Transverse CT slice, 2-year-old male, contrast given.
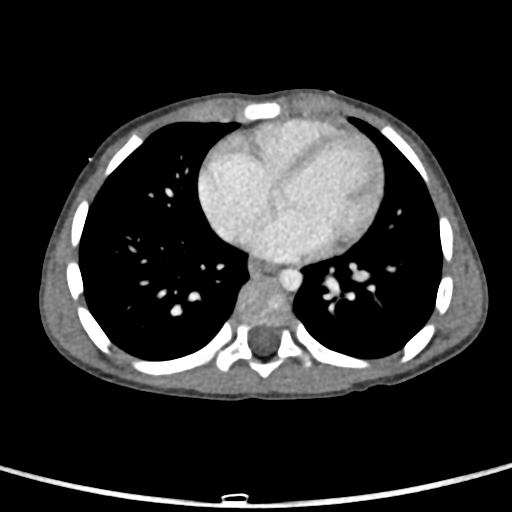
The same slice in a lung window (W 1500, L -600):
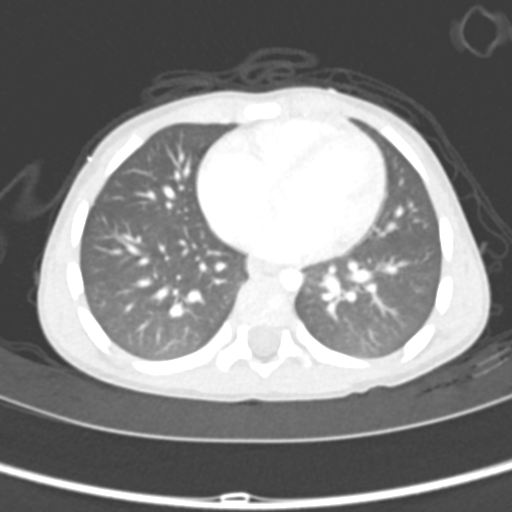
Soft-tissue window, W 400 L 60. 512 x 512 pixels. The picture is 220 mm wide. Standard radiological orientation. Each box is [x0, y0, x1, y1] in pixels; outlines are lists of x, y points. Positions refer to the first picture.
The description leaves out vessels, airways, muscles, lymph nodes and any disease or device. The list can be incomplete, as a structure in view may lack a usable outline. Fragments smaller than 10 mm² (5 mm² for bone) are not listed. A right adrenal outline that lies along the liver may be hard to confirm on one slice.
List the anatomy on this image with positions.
[{"structure": "spinal canal", "location": ["[250, 327, 278, 354]"]},
{"structure": "right lung", "location": ["outline 182,122 235,125 203,157 197,170 196,191 210,229 220,240 245,255 247,278 240,285 227,318 204,345 170,359 146,359 117,345 92,314 80,270 80,242 88,212 108,177 155,132 with a hole 193,289 200,293 201,299 189,303 185,298 with a hole 177,301 183,305 184,312 181,316 172,317 169,309"]},
{"structure": "left lung", "location": ["outline 355,121 376,130 419,175 437,218 441,249 439,281 428,317 399,348 377,357 351,355 328,347 307,329 294,308 294,301 306,278 304,270 322,263 327,265 318,284 323,289 320,297 334,319 337,318 338,303 343,300 353,302 360,285 382,311 386,308 376,293 377,286 369,269 350,259 346,277 355,285 348,289 336,275 337,268 333,263 373,230 379,231 375,222 386,197 386,166 382,152 with a hole 390,261 403,263 394,274 376,268"]},
{"structure": "heart", "location": ["outline 306,116 338,118 373,144 382,165 381,194 368,225 344,250 305,263 281,263 230,243 214,229 200,201 199,177 209,152 233,132 271,120"]},
{"structure": "esophagus", "location": ["[258, 260, 280, 275]"]},
{"structure": "bones", "location": ["[67, 263, 82, 298]", "[71, 201, 87, 245]", "outline 79,308 85,309 91,315 108,339 109,343 106,346 106,352 99,348 88,335 80,321 78,314", "outline 134,135 138,137 141,140 141,142 109,173 106,173 106,170 112,158", "outline 226,323 229,325 231,330 230,338 216,350 207,361 199,365 168,374 146,373 139,370 134,365 137,362 163,362 174,360 193,354 205,347 219,333", "outline 243,325 248,328 246,334 247,346 249,348 251,355 248,359 238,358 234,360 226,370 222,370 218,367 216,363 218,355 220,352 225,350 236,340 237,330 240,326", "[245, 103, 279, 119]", "outline 284,331 287,331 289,333 292,342 300,350 300,353 297,355 289,355 284,357 281,362 264,377 255,370 250,365 250,363 269,364 279,360 281,358 278,355 278,350 281,344 281,339", "outline 299,324 301,324 306,332 323,347 333,352 360,360 364,362 366,365 363,367 345,367 318,360 298,338 297,327", "outline 385,127 389,127 392,129 411,148 424,169 427,177 426,180 408,158 382,132 382,130", "[402, 325, 433, 361]", "[436, 277, 452, 313]", "[440, 218, 452, 259]"]},
{"structure": "skin surface", "location": ["outline 294,88 328,90 380,109 410,128 428,148 451,188 485,275 487,312 475,338 450,359 412,378 344,395 313,399 216,400 153,393 101,379 63,356 49,339 40,316 42,265 70,191 100,145 131,120 189,98 215,93 262,93"]}]